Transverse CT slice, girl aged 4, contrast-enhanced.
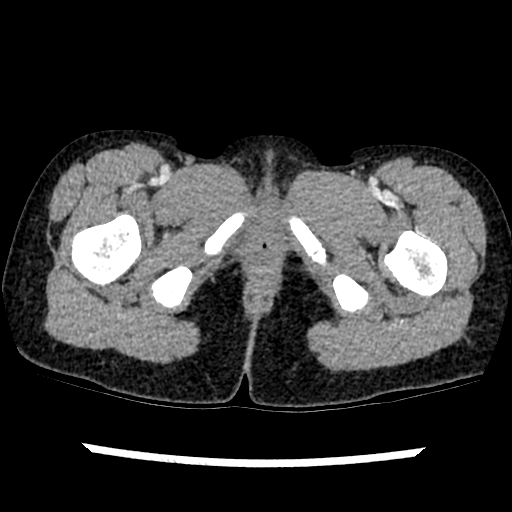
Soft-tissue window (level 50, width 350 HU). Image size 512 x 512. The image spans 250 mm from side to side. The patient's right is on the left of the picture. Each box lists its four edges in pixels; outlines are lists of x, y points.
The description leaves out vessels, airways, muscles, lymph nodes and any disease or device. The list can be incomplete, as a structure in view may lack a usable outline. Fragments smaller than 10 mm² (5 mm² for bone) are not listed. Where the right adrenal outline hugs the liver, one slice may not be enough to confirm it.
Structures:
- Right proximal femur: outline (122, 214) (127, 214) (136, 221) (141, 250) (120, 275) (106, 284) (97, 284) (81, 273) (72, 260) (74, 236) (86, 228) (105, 224)
- Left proximal femur: outline (407, 230) (411, 230) (433, 243) (445, 255) (447, 266) (445, 280) (439, 290) (429, 295) (422, 295) (402, 285) (384, 262) (385, 256) (396, 247) (400, 235)
- Other bones: left=152, top=266, right=192, bottom=307; outline (236, 213) (240, 213) (243, 216) (241, 225) (226, 239) (221, 248) (216, 253) (207, 253) (205, 251) (205, 243) (208, 238) (229, 217); outline (293, 217) (300, 219) (321, 244) (325, 253) (325, 260) (323, 263) (315, 261) (310, 255) (308, 255) (306, 250) (292, 231) (290, 220); left=333, top=274, right=368, bottom=311
- Outer skin contour: outline (113, 129) (165, 134) (200, 155) (213, 154) (244, 137) (279, 135) (305, 144) (329, 162) (341, 161) (363, 148) (387, 144) (431, 146) (466, 159) (485, 176) (510, 219) (510, 301) (485, 365) (471, 377) (444, 385) (360, 402) (308, 408) (269, 407) (243, 396) (215, 404) (153, 401) (110, 391) (35, 365) (18, 347) (1, 300) (1, 267) (26, 200) (48, 163) (74, 140)